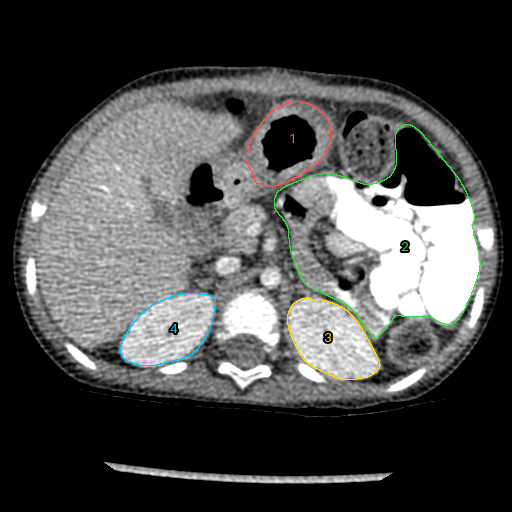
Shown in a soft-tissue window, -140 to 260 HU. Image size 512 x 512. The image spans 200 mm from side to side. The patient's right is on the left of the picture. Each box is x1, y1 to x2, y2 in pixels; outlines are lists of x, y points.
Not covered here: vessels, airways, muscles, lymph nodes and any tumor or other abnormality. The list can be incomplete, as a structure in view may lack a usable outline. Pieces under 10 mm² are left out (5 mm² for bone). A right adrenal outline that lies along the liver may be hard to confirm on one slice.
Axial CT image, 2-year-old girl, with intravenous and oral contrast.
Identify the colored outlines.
1: stomach
2: small bowel
3: left kidney
4: right kidney
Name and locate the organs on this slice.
[{"structure": "vertebral canal", "location": ["outline [240, 336, 250, 336, 259, 340, 266, 348, 267, 352, 265, 357, 261, 361, 249, 367, 239, 367, 233, 363, 227, 356, 226, 349, 228, 344, 233, 339]"]},
{"structure": "liver", "location": ["outline [151, 102, 180, 104, 213, 114, 228, 121, 235, 133, 220, 149, 191, 159, 180, 167, 176, 174, 181, 190, 179, 197, 168, 200, 155, 191, 148, 192, 149, 216, 175, 234, 188, 253, 190, 272, 185, 285, 145, 306, 113, 340, 88, 349, 72, 340, 57, 325, 46, 306, 38, 271, 40, 235, 60, 186, 87, 144, 113, 120]"]},
{"structure": "gallbladder", "location": ["x1=150 y1=195 x2=169 y2=223"]},
{"structure": "stomach", "location": ["outline [292, 101, 311, 104, 325, 115, 330, 125, 327, 150, 315, 165, 288, 181, 274, 186, 256, 183, 245, 160, 248, 143, 272, 110]"]},
{"structure": "pancreas", "location": ["outline [251, 204, 258, 204, 263, 209, 265, 214, 263, 216, 251, 218, 245, 221, 240, 228, 241, 241, 236, 244, 229, 243, 222, 234, 222, 228, 226, 217, 232, 211]"]},
{"structure": "duodenum", "location": ["outline [207, 157, 241, 159, 254, 189, 242, 203, 221, 212, 213, 249, 199, 255, 189, 249, 173, 225, 172, 210, 183, 196, 181, 171, 191, 162]"]},
{"structure": "small bowel", "location": ["outline [404, 124, 414, 126, 424, 135, 463, 185, 473, 208, 472, 227, 480, 265, 471, 295, 454, 323, 446, 325, 427, 316, 396, 315, 375, 339, 348, 306, 303, 282, 290, 251, 287, 226, 274, 208, 274, 197, 282, 187, 315, 174, 336, 174, 364, 184, 385, 179, 396, 164, 395, 133]"]},
{"structure": "large bowel", "location": ["outline [225, 96, 239, 96, 246, 98, 253, 103, 255, 111, 249, 117, 237, 119, 214, 108, 213, 104, 217, 103]", "outline [353, 108, 361, 108, 372, 114, 388, 118, 392, 122, 392, 162, 388, 170, 375, 180, 363, 180, 355, 177, 345, 166, 338, 150, 337, 136, 340, 122, 345, 113]", "outline [408, 320, 418, 320, 429, 325, 436, 334, 438, 348, 435, 355, 427, 362, 416, 367, 404, 369, 396, 367, 390, 361, 386, 350, 386, 337, 391, 329]"]},
{"structure": "right kidney", "location": ["outline [184, 293, 206, 294, 215, 298, 211, 325, 199, 347, 186, 357, 156, 365, 139, 365, 124, 359, 120, 346, 137, 317, 156, 302]"]},
{"structure": "left kidney", "location": ["outline [306, 297, 337, 304, 355, 318, 379, 360, 376, 372, 357, 379, 340, 379, 313, 367, 301, 357, 288, 329, 287, 314, 294, 302]"]},
{"structure": "bone", "location": ["x1=26 y1=258 x2=36 y2=293", "x1=31 y1=202 x2=45 y2=221", "x1=67 y1=344 x2=95 y2=368", "x1=161 y1=362 x2=185 y2=374", "outline [247, 293, 261, 296, 272, 306, 276, 319, 270, 332, 275, 332, 279, 336, 273, 345, 263, 341, 253, 333, 241, 332, 225, 338, 217, 337, 219, 333, 227, 332, 225, 327, 220, 324, 225, 318, 224, 314, 230, 303]", "x1=218 y1=362 x2=270 y2=387", "x1=298 y1=363 x2=322 y2=381", "x1=389 y1=368 x2=424 y2=391", "x1=467 y1=288 x2=483 y2=327", "x1=476 y1=228 x2=493 y2=249"]},
{"structure": "body surface (skin)", "location": ["outline [205, 65, 281, 66, 353, 74, 390, 82, 419, 96, 440, 112, 475, 151, 491, 183, 501, 218, 501, 281, 493, 310, 477, 343, 459, 366, 434, 389, 407, 401, 361, 409, 272, 409, 144, 397, 106, 391, 77, 381, 67, 375, 38, 344, 20, 308, 12, 269, 16, 222, 34, 175, 72, 126, 121, 86, 158, 70]"]}]